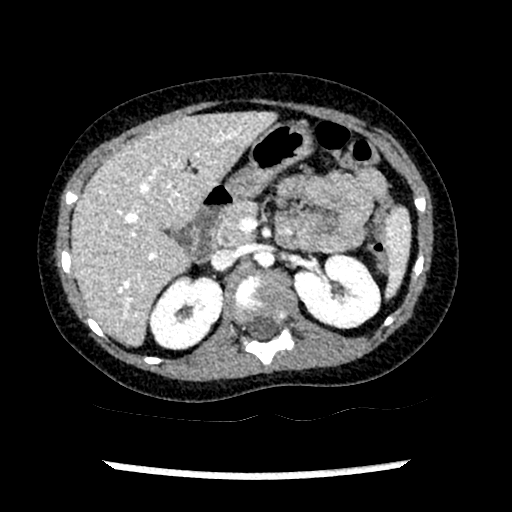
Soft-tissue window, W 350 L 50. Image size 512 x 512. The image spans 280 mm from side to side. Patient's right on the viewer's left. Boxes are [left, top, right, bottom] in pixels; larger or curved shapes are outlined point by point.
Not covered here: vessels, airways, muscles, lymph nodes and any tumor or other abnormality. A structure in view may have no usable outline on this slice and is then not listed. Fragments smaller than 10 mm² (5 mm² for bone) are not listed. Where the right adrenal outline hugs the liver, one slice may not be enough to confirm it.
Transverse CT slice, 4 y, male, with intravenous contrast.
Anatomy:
- Liver: outline 258,111 275,112 277,117 205,191 189,222 164,231 187,254 189,267 165,283 157,293 148,312 141,344 132,347 117,340 93,315 74,273 72,224 75,207 84,188 114,154 174,120 198,114; 69.4 cm²
- Right kidney: outline 180,276 206,277 213,280 221,289 222,306 219,316 198,343 185,349 172,349 156,342 149,319 158,299; 12.2 cm²
- Duodenum: [190, 229, 215, 263]; [274, 226, 297, 249]; 3.7 cm²
- Stomach: outline 284,121 297,122 308,128 313,140 313,153 280,171 252,199 237,201 227,206 214,228 196,228 194,225 206,193 215,184 240,170 246,164 253,144 272,126; 14.2 cm²
- Pancreas: [216, 201, 257, 245]; 3.7 cm²
- Spinal canal: [248, 314, 276, 339]
- Small intestine: outline 369,167 383,174 389,191 375,200 368,218 369,231 358,247 339,252 306,251 300,247 298,237 290,227 276,223 276,188 286,177 295,173 325,175 333,169 351,172; 21.8 cm²
- Left kidney: outline 340,254 361,262 380,292 377,311 352,328 335,327 316,318 298,295 293,283 295,274 304,269 321,278 333,299 342,298 345,294 344,287 338,281 330,279 324,268 329,257; 12.6 cm²
- Large intestine: outline 320,118 341,124 368,140 379,154 379,164 352,170 344,169 329,153 317,144 313,137 311,125; outline 387,194 392,198 395,205 388,213 385,220 385,239 387,252 387,272 385,275 377,269 374,256 369,250 367,243 371,233 371,221 378,203 378,199; 10.1 cm²
- Spleen: [385, 206, 411, 298]; 5.3 cm²
- Bones: [61, 251, 70, 272]; [66, 192, 77, 203]; [88, 319, 102, 335]; [145, 357, 160, 364]; [236, 276, 259, 306]; outline 284,330 288,332 290,339 293,342 293,345 290,349 278,350 273,355 269,363 265,364 255,354 246,351 245,347 247,344 245,343 249,343 251,341 267,343 274,339 277,339; [386, 318, 391, 323]; [414, 256, 423, 275]; [415, 198, 425, 211]
- Skin surface: outline 261,72 304,74 344,84 375,98 407,125 433,162 451,202 458,250 453,297 429,339 399,366 369,381 341,386 271,387 200,403 169,401 139,393 116,382 86,360 63,337 52,319 38,269 38,230 46,197 74,142 112,108 142,94 177,84